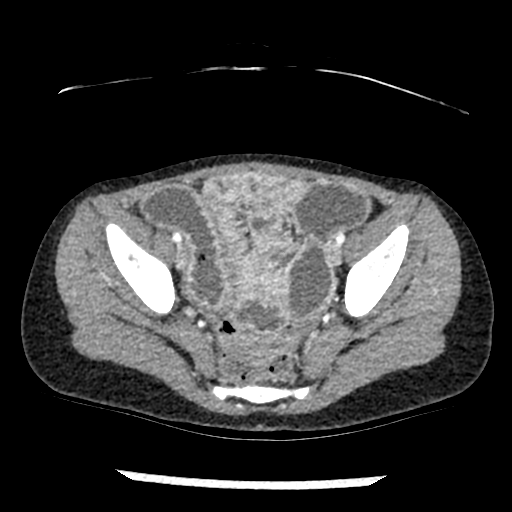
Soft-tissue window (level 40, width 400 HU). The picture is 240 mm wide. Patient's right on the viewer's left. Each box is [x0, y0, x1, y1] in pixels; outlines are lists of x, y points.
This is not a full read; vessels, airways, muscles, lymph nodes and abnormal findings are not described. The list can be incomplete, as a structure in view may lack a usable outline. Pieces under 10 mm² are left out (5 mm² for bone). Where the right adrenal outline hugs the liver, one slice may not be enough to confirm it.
CT, axial slice, 5 y, female, with intravenous contrast.
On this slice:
| Organ or tissue | Where |
|---|---|
| Small intestine | outline 243,171 268,172 293,179 345,182 363,190 372,204 364,221 353,229 336,233 327,244 335,284 322,310 314,317 292,321 270,332 255,331 224,311 199,304 187,289 190,254 185,239 174,231 154,225 140,210 144,195 164,184 179,183 199,190 209,178 |
| Large intestine | outline 226,316 233,318 246,329 257,334 267,335 279,330 294,329 299,334 299,343 294,349 282,350 263,356 251,355 235,345 220,347 214,335 214,325 217,321 |
| Rectum | [218, 347, 293, 382] |
| Gonad (ovary) | [294, 321, 313, 332] |
| Bones | outline 111,223 118,226 135,244 163,263 168,269 174,289 174,301 167,312 159,313 147,306 118,269 107,240 106,227; [213, 386, 308, 402]; outline 402,224 408,229 408,239 399,269 382,296 367,313 361,316 352,315 347,310 344,300 347,276 351,268 |
| Skin surface | outline 235,153 274,153 334,162 416,182 444,200 471,233 491,287 491,344 485,364 475,380 450,398 412,411 360,425 303,433 244,433 166,421 70,397 48,386 26,357 21,319 26,285 36,253 60,210 78,193 105,180 195,158 |